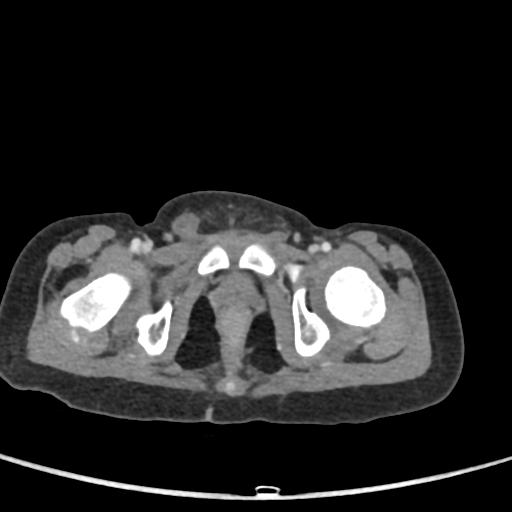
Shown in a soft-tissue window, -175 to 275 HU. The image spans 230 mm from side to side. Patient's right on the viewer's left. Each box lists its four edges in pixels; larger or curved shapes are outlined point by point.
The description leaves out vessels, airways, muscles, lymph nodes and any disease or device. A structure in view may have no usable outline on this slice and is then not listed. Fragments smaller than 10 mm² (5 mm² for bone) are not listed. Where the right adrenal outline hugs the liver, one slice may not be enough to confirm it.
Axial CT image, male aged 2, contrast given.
Anatomy:
Rectum at left=216, top=306, right=251, bottom=373. The prostate is at left=215, top=270, right=258, bottom=304. Right proximal femur: outline (107, 272) (116, 272) (126, 276) (131, 284) (130, 291) (117, 312) (103, 326) (93, 332) (78, 327) (76, 329) (79, 340) (77, 340) (68, 329) (62, 314) (62, 304) (68, 296). Left proximal femur: outline (345, 266) (353, 266) (364, 270) (383, 292) (385, 314) (378, 323) (367, 326) (353, 325) (335, 317) (326, 306) (324, 297) (326, 283) (333, 273). Other bones: left=137, top=305, right=171, bottom=354; left=199, top=248, right=227, bottom=273; left=240, top=246, right=273, bottom=274; outline (298, 291) (303, 293) (303, 300) (307, 310) (324, 323) (329, 333) (321, 348) (311, 355) (303, 355) (299, 353) (296, 348) (292, 307) (294, 296). Skin surface at outline (210, 190) (257, 196) (327, 226) (382, 224) (404, 230) (419, 239) (445, 271) (459, 311) (463, 362) (451, 390) (441, 400) (423, 409) (363, 423) (208, 424) (136, 421) (99, 415) (1, 382) (1, 286) (23, 248) (38, 232) (58, 220) (86, 214) (118, 213) (144, 219) (178, 196).